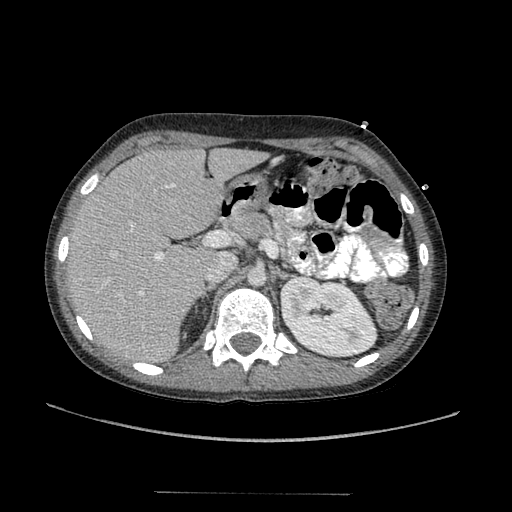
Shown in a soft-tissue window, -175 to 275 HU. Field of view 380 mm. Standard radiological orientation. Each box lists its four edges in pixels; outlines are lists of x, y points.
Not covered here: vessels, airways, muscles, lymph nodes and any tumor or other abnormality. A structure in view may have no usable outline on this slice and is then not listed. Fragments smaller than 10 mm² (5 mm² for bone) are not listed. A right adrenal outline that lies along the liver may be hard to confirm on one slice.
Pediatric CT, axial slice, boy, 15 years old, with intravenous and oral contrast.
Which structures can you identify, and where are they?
Spinal canal at left=229, top=332, right=261, bottom=356. The liver is at outline (182, 147) (203, 148) (206, 165) (210, 163) (212, 148) (256, 150) (267, 152) (269, 156) (223, 183) (215, 215) (206, 227) (184, 238) (166, 239) (169, 244) (203, 247) (217, 252) (205, 269) (204, 287) (192, 299) (180, 323) (175, 353) (161, 362) (123, 359) (98, 343) (92, 329) (78, 316) (69, 301) (63, 274) (72, 223) (83, 201) (117, 167) (145, 152). The stomach is at left=226, top=171, right=269, bottom=210. The pancreas is at left=232, top=213, right=272, bottom=242. Duodenum at left=216, top=199, right=238, bottom=223. The small intestine is at outline (367, 178) (379, 180) (389, 189) (405, 220) (405, 252) (409, 267) (403, 276) (362, 284) (340, 277) (319, 279) (301, 274) (280, 261) (271, 220) (263, 211) (266, 198) (276, 184) (295, 182) (316, 199) (340, 187) (352, 188). The large intestine is at left=303, top=155, right=359, bottom=196; left=364, top=280, right=415, bottom=330. Right adrenal gland at outline (208, 286) (208, 312) (204, 318) (201, 311) (202, 305) (199, 305) (199, 308) (195, 315) (194, 307). The left adrenal gland is at outline (267, 260) (277, 265) (283, 271) (293, 275) (289, 277) (276, 279) (272, 286) (271, 274) (267, 264). The left kidney is at outline (296, 276) (307, 276) (321, 284) (339, 282) (348, 287) (375, 326) (377, 336) (373, 345) (355, 355) (332, 357) (301, 344) (284, 324) (280, 303) (282, 286). The bones are at left=58, top=237, right=68, bottom=261; left=76, top=316, right=92, bottom=339; outline (94, 175) (97, 176) (98, 180) (94, 188) (86, 194) (83, 194) (81, 192) (82, 186); left=133, top=363, right=162, bottom=375; outline (242, 288) (256, 291) (268, 300) (273, 314) (272, 327) (275, 337) (280, 333) (283, 334) (296, 349) (295, 353) (283, 351) (275, 365) (267, 359) (256, 358) (246, 370) (234, 358) (228, 358) (217, 366) (214, 364) (212, 352) (216, 344) (214, 342) (210, 348) (204, 349) (206, 335) (216, 328) (222, 300) (233, 291) with a hole (241, 331) (257, 334) (262, 342) (255, 351) (245, 357) (240, 355) (229, 342) (234, 334); outline (373, 353) (377, 353) (378, 356) (372, 362) (359, 367) (356, 367) (354, 365) (359, 359); left=401, top=194, right=413, bottom=213; left=407, top=307, right=418, bottom=329; left=419, top=244, right=428, bottom=265. Skin surface at outline (175, 112) (259, 116) (300, 114) (338, 118) (367, 127) (390, 150) (423, 190) (439, 225) (446, 262) (445, 289) (435, 324) (418, 352) (397, 374) (373, 389) (349, 397) (287, 403) (201, 403) (155, 397) (122, 387) (97, 375) (74, 354) (54, 320) (44, 277) (46, 243) (56, 207) (82, 166) (120, 128) (145, 116).